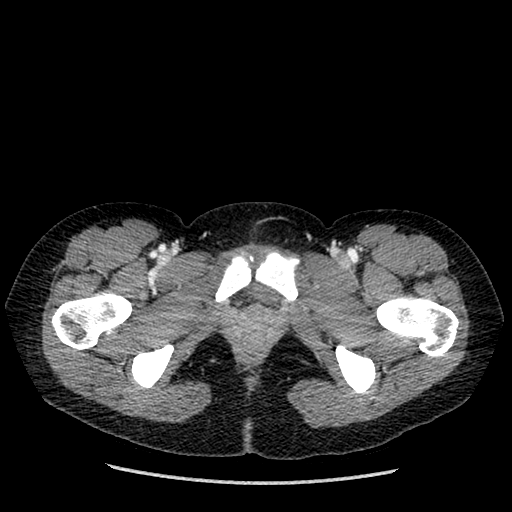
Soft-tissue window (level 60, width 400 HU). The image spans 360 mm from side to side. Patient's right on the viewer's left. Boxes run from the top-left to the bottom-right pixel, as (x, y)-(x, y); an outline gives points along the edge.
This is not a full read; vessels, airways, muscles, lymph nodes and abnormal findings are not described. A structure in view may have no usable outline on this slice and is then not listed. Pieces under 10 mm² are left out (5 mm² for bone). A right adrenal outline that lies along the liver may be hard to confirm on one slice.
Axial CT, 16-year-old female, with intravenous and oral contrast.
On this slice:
| Label | Position |
|---|---|
| Urinary bladder | outline (254, 285) (261, 285) (273, 289) (278, 295) (278, 301) (274, 304) (270, 304) (255, 299) (250, 295) (250, 289); 2.1 cm² |
| Rectum | outline (250, 334) (255, 335) (259, 339) (259, 348) (253, 357) (247, 358) (244, 355) (241, 348) (241, 339) (245, 335); 1.9 cm² |
| Right proximal femur | outline (107, 295) (120, 296) (128, 301) (130, 304) (129, 315) (117, 325) (102, 330) (95, 344) (90, 347) (79, 349) (63, 342) (56, 333) (53, 324) (53, 317) (58, 308) (68, 302); 14.1 cm² |
| Left proximal femur | outline (400, 298) (428, 300) (452, 312) (457, 319) (457, 326) (454, 339) (446, 351) (437, 355) (425, 353) (420, 349) (420, 344) (426, 340) (423, 335) (400, 333) (388, 329) (380, 323) (377, 317) (378, 307) (390, 300); 14.9 cm² |
| Other bones | (105, 328)-(112, 333); outline (166, 344) (171, 345) (173, 347) (173, 351) (163, 373) (150, 387) (142, 387) (134, 381) (132, 375) (132, 363) (134, 358) (141, 352) (151, 352) (163, 347); outline (237, 256) (242, 257) (247, 262) (251, 278) (246, 285) (235, 291) (224, 301) (217, 301) (216, 292) (224, 277) (227, 268) (232, 262) (233, 258); outline (272, 252) (276, 252) (286, 259) (294, 258) (297, 260) (293, 267) (293, 279) (297, 290) (297, 296) (291, 301) (287, 300) (285, 296) (275, 288) (259, 281) (255, 276) (259, 266); outline (338, 346) (343, 346) (349, 351) (362, 357) (368, 358) (372, 361) (375, 368) (375, 377) (373, 383) (364, 393) (356, 393) (353, 388) (346, 382) (342, 375) (336, 359) (336, 348); (397, 333)-(401, 337) |
| Skin surface | outline (110, 202) (151, 204) (185, 220) (238, 202) (288, 204) (325, 222) (354, 212) (377, 209) (425, 214) (456, 232) (485, 269) (501, 306) (501, 325) (493, 349) (472, 391) (458, 407) (392, 441) (364, 451) (307, 459) (266, 459) (255, 455) (192, 457) (149, 449) (114, 437) (59, 411) (43, 397) (20, 354) (6, 309) (8, 294) (18, 271) (37, 241) (67, 216) |